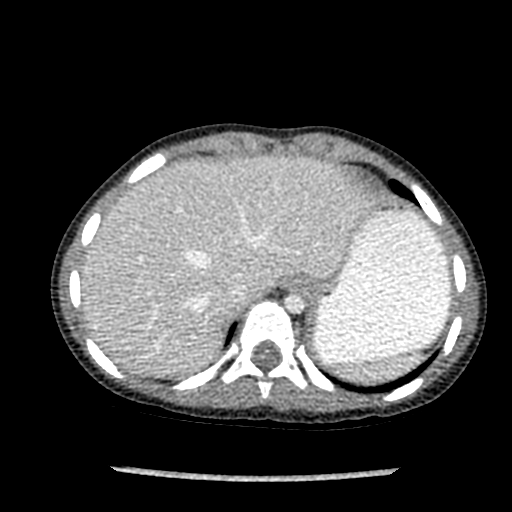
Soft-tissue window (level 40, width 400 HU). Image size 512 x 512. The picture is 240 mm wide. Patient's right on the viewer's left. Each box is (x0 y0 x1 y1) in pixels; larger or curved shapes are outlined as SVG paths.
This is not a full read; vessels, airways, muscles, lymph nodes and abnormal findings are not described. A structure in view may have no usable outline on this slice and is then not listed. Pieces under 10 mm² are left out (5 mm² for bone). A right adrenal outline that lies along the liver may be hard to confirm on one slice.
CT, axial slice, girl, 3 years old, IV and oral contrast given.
Outlined structures:
| Label | Position |
|---|---|
| Liver | outline M288 155L327 161L381 199L355 226L335 272L325 280L304 269H290L283 273L271 288L249 300L233 314L214 356L190 374L144 377L118 367L90 330L80 288L82 266L92 239L118 201L136 183L173 163L222 157Z |
| Spinal canal | outline M263 340L270 341L277 345L281 350L282 355L281 362L268 371L260 369L250 360L249 357L254 345Z |
| Esophagus | outline M292 272H306L311 274L317 280V287L311 293L293 292L284 289L280 285V281L283 277Z |
| Stomach | outline M391 198L407 202L421 212L436 227L447 250L453 297L444 333L431 347L378 359H331L321 363L310 344L311 308L315 296L321 287L337 277L358 226Z |
| Spleen | outline M411 353H426V356L408 373L378 385H360L345 381L333 375L327 365L331 362L373 363Z |
| Left lung | (390 180 412 198) |
| Bones | (69 271 80 306); (81 214 100 244); outline M88 340H91L98 347L113 364L121 377H116L106 371L92 357L87 345Z; outline M157 154H161L165 158V161L162 165L138 180H129L133 171L138 166L144 161Z; outline M222 359L213 375L203 384L195 388L189 389H180L175 387L189 377L206 370Z; outline M266 301L274 302L281 307L289 318L294 344L291 354L296 362L295 366L306 382L303 388L287 376L269 375L281 363L282 354L279 346L268 338L259 341L251 351L250 361L262 373L260 376L244 373L227 383L222 378L242 351L240 338L249 312L255 305Z; (225 344 238 357); (258 382 270 397); outline M300 346H303L305 354L321 374L330 382L332 385V388L330 390L323 389L312 382L306 368L296 354V351Z; (385 379 421 400); (413 186 441 223); (445 317 461 353); (453 256 465 291) |
| Skin surface | outline M218 123L270 127L329 126L354 132L404 158L447 202L464 226L479 258L487 304L483 331L471 359L441 395L425 405L396 415L337 423L210 419L125 399L101 385L81 366L60 332L51 300L52 267L68 226L94 191L138 151L169 134Z |